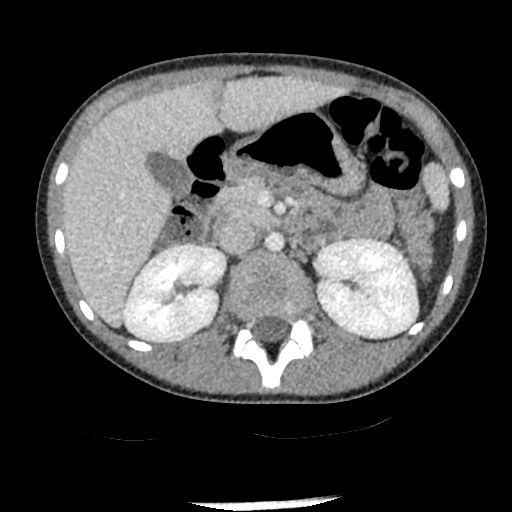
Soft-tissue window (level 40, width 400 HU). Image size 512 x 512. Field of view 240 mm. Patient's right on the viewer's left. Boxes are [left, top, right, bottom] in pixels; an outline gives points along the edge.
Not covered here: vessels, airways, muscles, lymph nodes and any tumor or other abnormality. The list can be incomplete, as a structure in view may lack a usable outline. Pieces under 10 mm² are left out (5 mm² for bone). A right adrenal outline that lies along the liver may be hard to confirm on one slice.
CT, axial slice, female aged 7, IV contrast given.
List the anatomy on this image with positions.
Vertebral canal: [252, 312, 287, 342]. Liver: outline 272,76 303,78 344,87 347,91 315,107 289,111 247,132 230,129 208,132 180,156 159,147 145,151 142,156 145,171 153,185 169,198 169,204 146,257 125,290 119,310 119,325 109,325 82,294 66,242 66,185 70,166 82,140 109,111 140,96 197,82 210,81 218,88 231,79. The gallbladder is at [144, 150, 192, 196]. The spleen is at [422, 161, 450, 213]. The stomach is at outline 305,109 316,109 324,114 348,152 364,170 367,182 358,195 339,197 290,175 240,173 233,165 229,150 236,140 287,114. Pancreas: [215, 176, 278, 232]. The duodenum is at [203, 210, 222, 246]; [281, 213, 339, 251]. The small bowel is at outline 271,173 299,180 333,198 342,200 358,198 371,183 386,191 391,198 395,216 394,230 386,241 374,237 344,236 336,220 327,213 294,211 291,209 295,203 293,197 290,195 276,197 268,184 268,174. Large bowel: outline 210,134 217,134 226,139 227,158 236,176 229,180 213,199 212,207 205,219 200,243 177,242 153,251 168,218 172,202 184,196 192,186 194,177 185,157 198,141; outline 345,94 371,96 389,105 418,131 426,145 427,156 421,168 420,181 434,219 432,269 427,289 422,288 411,265 398,228 393,197 370,180 365,166 344,143 327,113 329,102. Right kidney at outline 182,244 213,248 224,256 224,272 213,286 218,295 217,310 205,326 177,341 160,343 141,339 132,334 123,322 128,292 136,276 155,255. Left kidney: outline 350,238 386,242 403,256 415,279 419,302 418,316 405,331 382,339 361,337 339,326 320,305 316,296 319,277 313,266 314,257 332,242. Bone at [55, 163, 68, 184]; [55, 230, 64, 252]; [79, 301, 93, 319]; [129, 341, 150, 351]; outline 299,320 305,322 310,331 312,349 302,358 290,360 279,377 279,384 274,387 267,387 262,383 262,375 257,364 251,359 235,355 234,348 238,334 241,330 248,330 251,335 250,339 263,350 268,363 273,365 278,360 281,351 291,339 290,334 293,325; [410, 323, 422, 333]; [443, 276, 452, 293]; [450, 168, 464, 187]; [456, 221, 466, 240]. Body surface (skin) at outline 223,52 315,55 353,62 386,73 418,91 443,114 475,164 486,212 485,251 475,289 461,316 442,341 414,368 381,389 354,399 315,404 224,403 176,395 131,375 94,349 69,321 50,287 36,238 36,198 48,154 68,120 99,88 128,71 162,60.